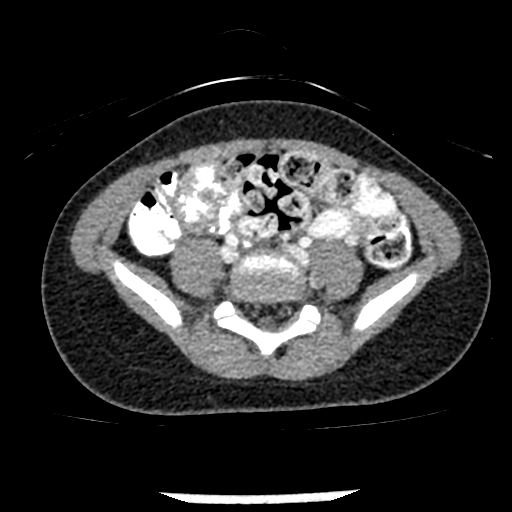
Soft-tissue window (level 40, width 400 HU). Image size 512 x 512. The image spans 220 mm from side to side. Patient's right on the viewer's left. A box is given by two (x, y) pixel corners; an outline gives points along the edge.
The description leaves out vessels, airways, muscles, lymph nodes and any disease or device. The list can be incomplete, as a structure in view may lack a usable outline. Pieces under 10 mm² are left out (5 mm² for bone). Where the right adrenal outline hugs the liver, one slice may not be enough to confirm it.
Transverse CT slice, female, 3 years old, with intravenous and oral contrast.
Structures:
The large intestine is at outline (165, 169) (177, 170) (173, 207) (181, 226) (182, 237) (171, 252) (161, 256) (147, 256) (140, 253) (131, 243) (127, 234) (128, 218) (142, 189) (153, 177); outline (247, 150) (298, 150) (318, 154) (355, 172) (355, 196) (348, 205) (313, 201) (311, 220) (297, 235) (283, 232) (274, 239) (248, 239) (236, 228) (245, 207) (244, 200) (236, 188) (225, 186) (218, 178) (220, 163) (226, 156); (363, 211)-(412, 270). Small intestine at outline (216, 158) (221, 159) (216, 171) (218, 182) (225, 188) (237, 190) (243, 208) (233, 229) (223, 236) (187, 238) (174, 204) (180, 169) (189, 162); outline (359, 172) (369, 175) (385, 191) (392, 194) (399, 209) (378, 218) (368, 229) (359, 248) (336, 239) (315, 239) (308, 235) (306, 229) (326, 206) (349, 207) (354, 203) (359, 187). Bones: outline (117, 262) (122, 264) (133, 274) (167, 297) (177, 309) (180, 317) (180, 322) (177, 325) (171, 325) (166, 322) (144, 299) (125, 285) (116, 274) (114, 265); outline (224, 302) (231, 304) (237, 316) (264, 332) (276, 334) (287, 329) (299, 318) (302, 309) (307, 305) (313, 306) (316, 309) (319, 315) (319, 321) (313, 330) (295, 335) (279, 344) (271, 352) (264, 353) (253, 340) (223, 327) (218, 323) (214, 314) (218, 306); (256, 256)-(292, 270); outline (412, 274) (416, 278) (415, 282) (413, 286) (401, 298) (368, 326) (362, 329) (356, 326) (356, 321) (362, 309) (368, 302). Skin surface: outline (239, 100) (300, 101) (341, 112) (402, 153) (445, 187) (465, 208) (479, 232) (487, 255) (489, 300) (472, 343) (457, 363) (437, 380) (404, 397) (370, 405) (155, 416) (129, 411) (105, 401) (85, 387) (67, 367) (48, 329) (41, 283) (48, 241) (63, 208) (94, 174) (162, 126) (194, 110).